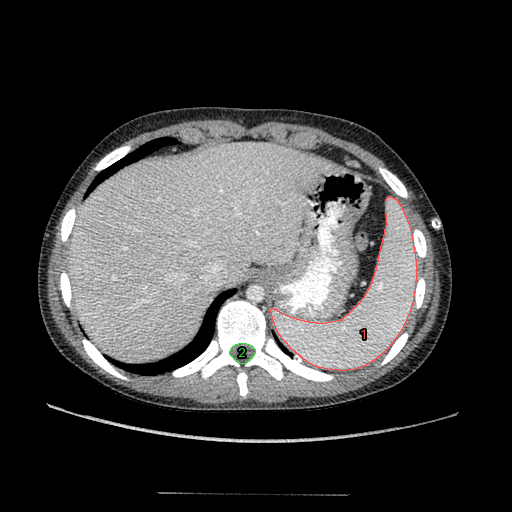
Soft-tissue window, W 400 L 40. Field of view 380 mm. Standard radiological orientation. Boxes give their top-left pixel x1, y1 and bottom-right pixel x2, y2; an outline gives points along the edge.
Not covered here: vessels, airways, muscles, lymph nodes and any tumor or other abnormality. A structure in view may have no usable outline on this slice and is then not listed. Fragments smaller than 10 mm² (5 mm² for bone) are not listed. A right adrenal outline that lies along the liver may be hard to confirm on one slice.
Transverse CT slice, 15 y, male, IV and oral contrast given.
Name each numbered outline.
1: spleen
2: spinal canal
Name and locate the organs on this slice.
Spinal canal: x1=229 y1=343 x2=255 y2=363. Right lung: outline [158, 138, 172, 138, 175, 140, 175, 142, 162, 145, 135, 161, 125, 164, 110, 175, 108, 175, 95, 186, 92, 186, 95, 178, 103, 170, 115, 164, 119, 160, 125, 158, 147, 142, 151, 142]; outline [228, 291, 231, 292, 230, 295, 221, 302, 215, 314, 211, 338, 207, 346, 196, 357, 173, 369, 165, 369, 161, 372, 157, 371, 155, 373, 137, 373, 125, 367, 128, 365, 142, 366, 145, 364, 156, 364, 183, 350, 191, 344, 198, 335, 204, 323, 206, 313, 213, 302, 222, 293]; 12.4 cm². Esophagus at x1=244 y1=268 x2=275 y2=288; 2.7 cm². Liver at outline [236, 141, 287, 146, 344, 167, 318, 176, 301, 193, 302, 221, 293, 256, 279, 265, 251, 263, 237, 284, 214, 295, 197, 331, 180, 349, 146, 363, 126, 362, 106, 355, 87, 336, 74, 310, 66, 253, 78, 208, 105, 180, 142, 160, 189, 154]; 206.2 cm². The spleen is at outline [388, 196, 398, 201, 407, 218, 415, 252, 415, 291, 407, 319, 389, 347, 366, 365, 345, 370, 312, 365, 278, 334, 270, 309, 309, 322, 341, 320, 361, 300, 372, 281, 386, 224, 385, 200]; 53.4 cm². Stomach: outline [338, 171, 359, 176, 370, 191, 367, 204, 353, 226, 358, 270, 336, 317, 324, 320, 291, 315, 275, 307, 268, 293, 276, 284, 277, 269, 292, 262, 300, 249, 304, 232, 304, 194, 317, 180]; 50.5 cm². The large intestine is at x1=356 y1=228 x2=369 y2=252; 1.4 cm². Bones: x1=60 y1=273 x2=71 y2=306; x1=61 y1=209 x2=75 y2=241; outline [83, 340, 87, 340, 91, 343, 105, 360, 125, 379, 118, 377, 99, 366, 86, 352, 83, 345]; outline [125, 146, 128, 146, 129, 149, 122, 157, 106, 167, 98, 170, 95, 168, 101, 160, 108, 154]; outline [236, 301, 253, 306, 262, 313, 265, 321, 265, 340, 261, 347, 263, 353, 269, 355, 266, 344, 270, 339, 292, 361, 330, 375, 331, 379, 310, 380, 293, 372, 281, 362, 280, 379, 259, 365, 247, 366, 256, 352, 248, 343, 236, 343, 230, 348, 229, 353, 238, 366, 229, 363, 223, 365, 205, 378, 200, 368, 188, 375, 176, 377, 173, 374, 176, 370, 192, 362, 211, 342, 219, 339, 218, 317, 226, 305] with a hole [218, 345, 223, 351, 215, 358, 214, 356, 218, 349]; x1=237 y1=372 x2=248 y2=396; outline [380, 168, 389, 172, 401, 182, 407, 193, 405, 197, 397, 194, 392, 189, 382, 175]; outline [404, 333, 406, 333, 408, 336, 403, 347, 390, 360, 383, 364, 382, 362, 396, 340]; x1=413 y1=230 x2=426 y2=257; x1=415 y1=279 x2=425 y2=307. Skin surface at outline [202, 107, 275, 108, 341, 118, 376, 134, 413, 173, 443, 228, 451, 267, 451, 294, 445, 323, 435, 345, 408, 377, 376, 395, 320, 409, 183, 411, 149, 405, 111, 391, 85, 375, 58, 350, 42, 318, 38, 266, 48, 221, 66, 185, 98, 143, 123, 124, 153, 112].